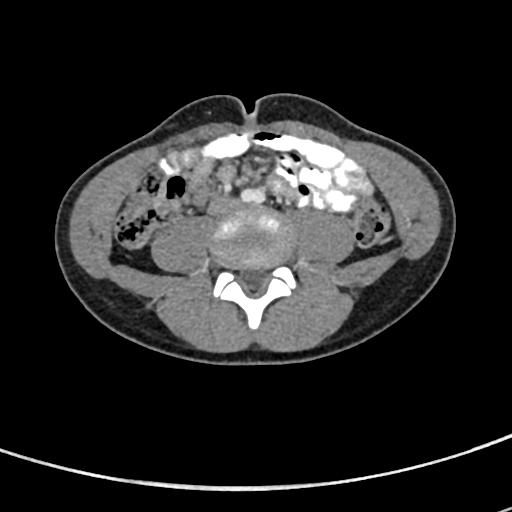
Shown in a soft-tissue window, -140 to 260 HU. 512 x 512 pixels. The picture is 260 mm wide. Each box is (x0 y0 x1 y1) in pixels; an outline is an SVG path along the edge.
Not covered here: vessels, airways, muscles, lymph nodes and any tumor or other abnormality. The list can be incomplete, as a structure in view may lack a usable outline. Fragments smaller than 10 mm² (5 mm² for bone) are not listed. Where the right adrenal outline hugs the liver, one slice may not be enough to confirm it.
Axial CT, boy, 8 years old, contrast given.
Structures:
[{"structure": "large intestine", "location": ["outline M152 164H158L167 176L179 175L184 178L182 215L162 227L143 250L130 252L116 240L113 231L114 220L128 191L141 172Z", "(353 200 392 248)"]},
{"structure": "small intestine", "location": ["outline M252 130L293 134L343 151L365 170L374 188L373 195L358 199L350 213L298 208L290 199L267 192L264 181L274 169L276 156L252 148L232 158L236 168L232 183H222L218 179L216 171L222 163L219 158L216 160L205 180L206 185L216 191L204 211L195 205H183L187 193L186 178L163 170L160 160L164 155L172 149L192 148L225 134Z"]},
{"structure": "bones", "location": ["outline M279 267H286L291 272L295 286L290 289L289 295L276 297L264 307L259 324L256 328H251L249 326L248 316L238 303L232 300L222 299L219 296H215L213 293L219 275L227 272L233 276L232 281L240 287L248 298L258 299L267 292L268 286L274 278L281 279L273 274V272Z", "(223 223 235 232)", "(260 217 277 228)"]},
{"structure": "skin surface", "location": ["outline M284 93L306 96L329 106L360 126L413 150L439 173L453 201L455 236L449 260L432 289L402 318L372 338L332 355L292 364L215 365L189 361L138 345L99 322L70 289L56 255V216L74 181L98 160L143 135L190 102L217 95L253 102Z"]}]